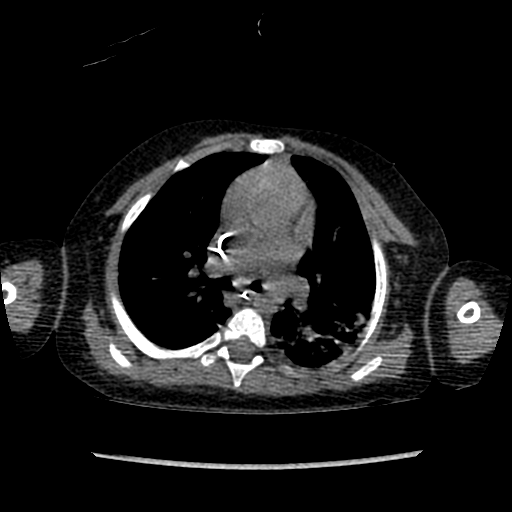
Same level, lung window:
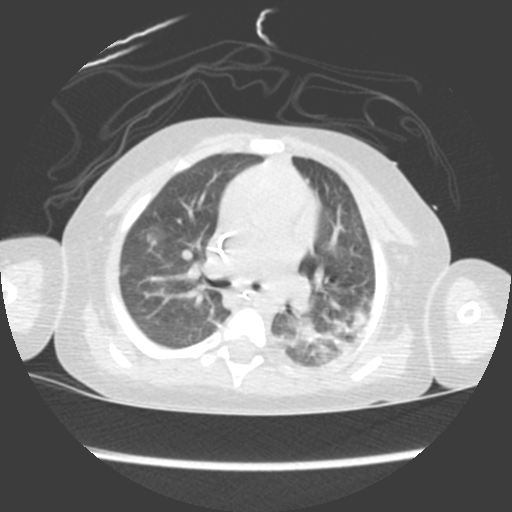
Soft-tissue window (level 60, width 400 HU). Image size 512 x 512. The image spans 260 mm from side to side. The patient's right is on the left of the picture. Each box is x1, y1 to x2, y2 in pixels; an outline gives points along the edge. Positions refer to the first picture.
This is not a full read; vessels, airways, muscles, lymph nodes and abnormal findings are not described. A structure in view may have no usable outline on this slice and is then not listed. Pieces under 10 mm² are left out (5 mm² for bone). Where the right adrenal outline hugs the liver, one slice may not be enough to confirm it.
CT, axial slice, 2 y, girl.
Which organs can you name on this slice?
Spinal canal, right lung, left lung, heart and esophagus.
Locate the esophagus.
At x1=234 y1=290 x2=254 y2=304.
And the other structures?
- Spinal canal: x1=229 y1=334 x2=253 y2=360
- Right lung: outline [222, 152, 247, 153, 249, 166, 225, 188, 219, 204, 217, 226, 205, 247, 204, 259, 195, 263, 186, 275, 192, 279, 201, 274, 211, 280, 226, 278, 230, 286, 220, 290, 221, 302, 230, 313, 222, 323, 216, 321, 216, 329, 204, 339, 186, 347, 166, 347, 146, 336, 130, 316, 122, 299, 118, 277, 124, 238, 150, 201, 175, 174, 207, 156] with a hole [203, 284, 206, 287, 200, 291, 202, 299, 198, 303, 194, 296, 189, 298, 186, 295]
- Left lung: outline [295, 155, 308, 156, 330, 166, 349, 186, 367, 230, 375, 268, 375, 291, 368, 317, 361, 321, 355, 339, 345, 343, 336, 358, 318, 367, 294, 363, 270, 331, 276, 312, 287, 303, 303, 311, 309, 295, 309, 286, 297, 274, 296, 268, 312, 244, 316, 202, 291, 163]
- Heart: outline [276, 158, 292, 165, 315, 200, 313, 234, 308, 248, 290, 270, 269, 274, 245, 273, 234, 266, 220, 237, 222, 198, 238, 175]
- Skeleton: x1=2 y1=282 x2=16 y2=304; x1=110 y1=344 x2=129 y2=366; outline [113, 298, 119, 303, 134, 327, 150, 343, 160, 350, 184, 350, 200, 344, 218, 333, 220, 336, 220, 340, 214, 346, 204, 350, 196, 357, 193, 355, 184, 357, 153, 357, 142, 351, 124, 331, 115, 312, 113, 306]; outline [146, 195, 149, 195, 149, 198, 143, 208, 135, 218, 123, 229, 123, 223, 128, 212, 141, 198]; x1=177 y1=161 x2=187 y2=169; x1=201 y1=356 x2=213 y2=365; x1=218 y1=346 x2=228 y2=358; x1=225 y1=309 x2=264 y2=345; outline [256, 356, 260, 356, 262, 361, 248, 370, 242, 376, 239, 384, 237, 386, 235, 385, 235, 376, 233, 375, 228, 365, 228, 362, 240, 365, 249, 365, 252, 363, 253, 359]; x1=251 y1=140 x2=282 y2=152; x1=352 y1=357 x2=381 y2=380; outline [375, 243, 382, 255, 385, 266, 385, 293, 383, 303, 381, 306, 381, 311, 376, 324, 367, 340, 364, 343, 362, 343, 366, 338, 368, 328, 375, 313, 373, 311, 377, 288, 377, 269, 374, 250]; x1=457 y1=301 x2=480 y2=323
- Outer skin contour: outline [205, 119, 332, 132, 361, 142, 386, 158, 432, 212, 454, 256, 489, 264, 510, 277, 510, 299, 493, 350, 478, 378, 463, 387, 433, 386, 412, 399, 353, 409, 275, 414, 212, 413, 115, 401, 73, 375, 51, 349, 22, 350, 1, 303, 1, 241, 60, 235, 90, 190, 128, 152, 166, 128]